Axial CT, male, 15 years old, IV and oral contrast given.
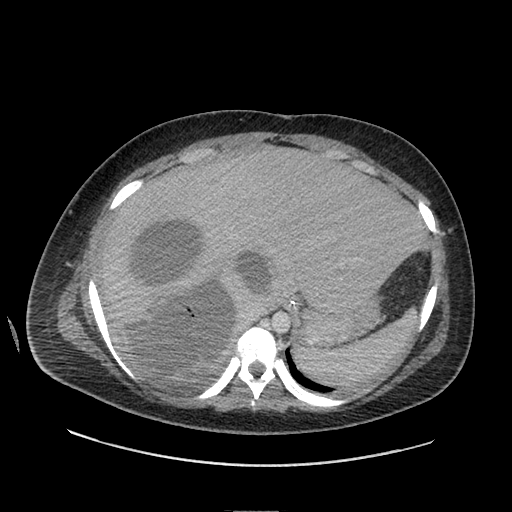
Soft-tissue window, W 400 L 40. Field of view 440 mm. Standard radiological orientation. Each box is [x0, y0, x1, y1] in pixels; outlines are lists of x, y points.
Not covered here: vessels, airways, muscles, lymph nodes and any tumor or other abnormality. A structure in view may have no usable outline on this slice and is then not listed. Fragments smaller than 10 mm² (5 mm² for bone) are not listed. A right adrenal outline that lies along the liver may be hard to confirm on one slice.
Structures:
Spinal canal: [248, 362, 265, 374]
Esophagus: [283, 293, 303, 311]; about 2.0 cm² on this slice
Liver: outline 271,148 300,148 346,164 378,183 415,211 427,232 429,250 416,251 406,257 368,298 341,313 317,309 307,303 301,292 294,290 238,334 223,369 209,386 185,394 158,389 143,381 127,365 108,328 99,273 106,232 128,199 154,179 170,172; about 374.3 cm² on this slice
Spleen: outline 413,307 417,311 416,320 404,345 383,367 358,383 340,385 314,379 302,371 296,360 293,347 296,344 311,349 328,349 350,344 399,319; about 31.6 cm² on this slice
Stomach: outline 375,296 378,297 379,319 372,328 358,337 327,347 307,346 298,337 300,316 307,308 320,314 339,316 357,309; about 18.8 cm² on this slice
Skeleton: outline 91,281 94,284 97,291 110,343 116,355 130,371 131,375 119,364 114,357 99,329 90,303 89,285; outline 136,181 141,183 140,186 118,205 113,208 111,207 112,202 118,192 124,186; outline 258,327 266,330 273,338 276,348 274,360 283,362 292,379 302,389 314,395 341,402 331,406 319,406 299,399 285,386 275,367 272,368 274,376 265,384 256,399 250,387 238,375 241,369 240,364 230,380 215,395 206,398 200,397 222,376 232,358 236,357 240,361 242,360 238,351 238,340 251,328 with a hole 256,359 266,367 261,377 263,380 259,382 251,381 252,376 248,371 248,365; outline 421,202 429,209 433,216 435,231 431,230 427,226 420,213 419,204; outline 432,287 435,287 436,289 433,307 424,325 420,328 421,313 423,306 427,295
Outer skin contour: outline 216,110 332,114 353,118 397,134 432,163 447,185 461,216 475,288 469,351 458,374 440,393 388,417 344,429 299,435 230,435 186,429 133,415 53,379 38,366 24,336 28,296 42,252 72,197 112,153 138,134 169,120